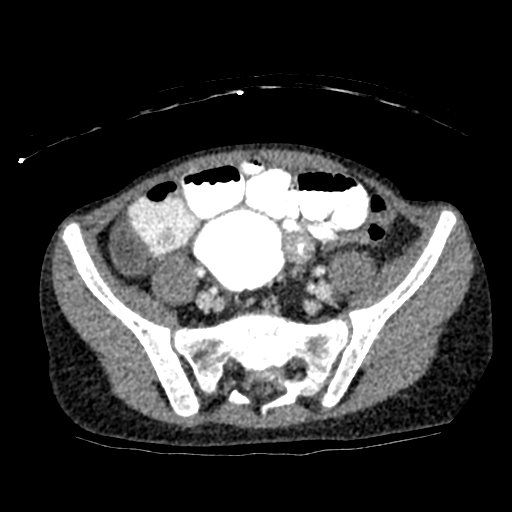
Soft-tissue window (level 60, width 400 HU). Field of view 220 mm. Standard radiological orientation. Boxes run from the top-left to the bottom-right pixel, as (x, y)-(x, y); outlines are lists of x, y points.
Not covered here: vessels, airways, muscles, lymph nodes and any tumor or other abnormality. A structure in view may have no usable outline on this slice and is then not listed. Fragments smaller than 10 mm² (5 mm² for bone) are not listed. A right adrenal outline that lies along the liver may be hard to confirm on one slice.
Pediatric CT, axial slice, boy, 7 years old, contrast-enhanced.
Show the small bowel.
Outline (246, 158) (257, 158) (278, 166) (326, 168) (354, 176) (362, 183) (367, 196) (364, 223) (357, 229) (327, 238) (308, 266) (293, 263) (262, 287) (250, 291) (227, 288) (199, 259) (182, 248) (161, 263) (154, 263) (137, 233) (121, 216) (121, 211) (156, 182).
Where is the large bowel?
At (109, 221)-(147, 275); outline (370, 191) (376, 191) (383, 196) (393, 216) (393, 223) (385, 239) (380, 244) (363, 243) (333, 249) (324, 253) (323, 247) (330, 239) (339, 235) (357, 231) (366, 224) (369, 214) (368, 192).
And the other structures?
- Bone: outline (73, 223) (79, 228) (94, 267) (113, 295) (142, 318) (169, 329) (171, 349) (177, 356) (197, 400) (196, 412) (183, 416) (175, 411) (140, 341) (86, 285) (62, 237) (66, 227); outline (443, 211) (451, 212) (455, 223) (437, 261) (418, 288) (384, 322) (347, 387) (333, 405) (328, 407) (322, 402) (345, 346) (337, 353) (328, 374) (315, 391) (304, 393) (304, 388) (293, 402) (268, 407) (264, 412) (262, 408) (265, 405) (287, 392) (284, 382) (301, 382) (308, 376) (310, 364) (302, 356) (293, 355) (279, 366) (255, 370) (246, 368) (227, 351) (215, 387) (207, 391) (201, 387) (186, 357) (175, 347) (174, 336) (178, 330) (215, 327) (251, 314) (267, 314) (305, 325) (341, 320) (348, 330) (347, 346) (353, 333) (349, 313) (379, 302) (405, 279) (423, 253); (229, 390)-(248, 403)
- Body surface (skin): outline (276, 142) (325, 150) (377, 172) (408, 196) (448, 204) (462, 216) (485, 269) (493, 324) (489, 357) (467, 398) (449, 419) (439, 425) (348, 442) (189, 448) (112, 439) (79, 427) (61, 409) (52, 391) (40, 317) (40, 271) (56, 229) (82, 206) (111, 194) (175, 158) (230, 145)